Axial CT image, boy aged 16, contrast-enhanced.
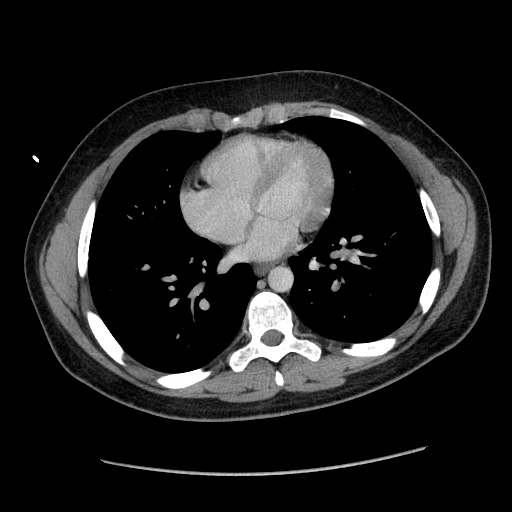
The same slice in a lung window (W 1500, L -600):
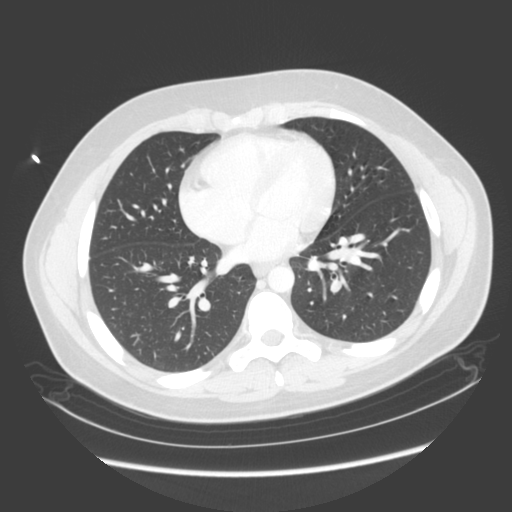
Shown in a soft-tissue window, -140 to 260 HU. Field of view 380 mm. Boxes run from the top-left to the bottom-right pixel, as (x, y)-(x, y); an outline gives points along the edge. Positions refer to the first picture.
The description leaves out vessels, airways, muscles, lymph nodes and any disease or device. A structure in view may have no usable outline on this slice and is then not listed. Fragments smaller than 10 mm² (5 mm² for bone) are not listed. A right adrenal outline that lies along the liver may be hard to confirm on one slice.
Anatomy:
[{"structure": "spinal canal", "location": ["(262, 330)-(280, 345)"]},
{"structure": "right lung", "location": ["outline (172, 130) (195, 134) (216, 132) (219, 135) (216, 141) (193, 157) (185, 170) (177, 197) (179, 211) (194, 234) (219, 247) (221, 256) (215, 266) (217, 275) (227, 273) (237, 264) (248, 264) (256, 278) (241, 323) (231, 340) (205, 364) (187, 371) (161, 371) (131, 355) (100, 315) (88, 274) (94, 220) (108, 183) (123, 160) (142, 141) (159, 132) with a hole (204, 258) (208, 263) (206, 274) (200, 269) with a hole (144, 263) (152, 268) (146, 272) (135, 269) with a hole (170, 273) (179, 278) (174, 283) (177, 287) (173, 292) (167, 288) (166, 282) (159, 280) (160, 276) with a hole (201, 279) (208, 280) (201, 295) (209, 301) (210, 308) (204, 311) (196, 305) (196, 323) (193, 325) (189, 299) (185, 296) with a hole (174, 296) (180, 300) (171, 308) (167, 303)"], "area": "134.4 cm²"},
{"structure": "left lung", "location": ["outline (308, 116) (344, 120) (376, 136) (409, 175) (429, 229) (431, 263) (413, 310) (397, 328) (372, 341) (343, 341) (322, 335) (298, 316) (290, 302) (294, 272) (289, 260) (313, 242) (332, 211) (336, 188) (332, 161) (324, 148) (306, 133) (282, 126) (295, 118) with a hole (356, 233) (364, 235) (357, 244) (364, 251) (378, 255) (361, 259) (370, 270) (339, 261) (337, 270) (322, 268) (321, 276) (306, 268) (313, 255) (319, 261) (329, 262) (327, 254) (338, 247) (339, 239) with a hole (341, 274) (347, 286) (333, 292) (329, 288) (331, 281)"], "area": "112.9 cm²"},
{"structure": "heart", "location": ["outline (242, 135) (292, 136) (320, 149) (331, 164) (333, 190) (327, 218) (307, 245) (287, 257) (265, 262) (247, 259) (227, 245) (197, 234) (182, 212) (182, 192) (193, 171) (222, 142)"], "area": "83.1 cm²"},
{"structure": "esophagus", "location": ["(254, 265)-(266, 277)"]},
{"structure": "bones", "location": ["outline (92, 204) (94, 206) (94, 214) (87, 249) (86, 266) (85, 271) (82, 275) (80, 274) (78, 269) (78, 244) (83, 221) (88, 212) (89, 207)", "outline (90, 313) (97, 316) (102, 321) (121, 348) (121, 363) (116, 361) (109, 355) (97, 340) (88, 321) (87, 316)", "(158, 370)-(208, 388)", "outline (261, 292) (271, 292) (284, 302) (291, 315) (292, 335) (298, 340) (311, 342) (319, 348) (319, 358) (316, 361) (295, 351) (289, 351) (277, 361) (263, 356) (255, 357) (242, 370) (233, 370) (229, 362) (231, 356) (246, 347) (251, 341) (248, 311) (253, 298) with a hole (271, 328) (279, 330) (285, 336) (279, 345) (267, 346) (259, 339) (266, 330)", "(234, 118)-(237, 121)", "(275, 372)-(283, 385)", "outline (332, 109) (354, 116) (359, 119) (361, 123) (341, 117) (331, 116) (330, 114)", "(344, 339)-(394, 356)", "outline (422, 191) (430, 199) (438, 216) (438, 234) (431, 228) (426, 217) (420, 197)", "outline (434, 270) (437, 270) (439, 272) (439, 282) (430, 306) (426, 311) (424, 311) (423, 306) (420, 302) (420, 296) (426, 281)"]},
{"structure": "skin surface", "location": ["outline (289, 70) (332, 72) (381, 90) (418, 116) (471, 168) (485, 194) (491, 225) (487, 294) (472, 328) (447, 351) (380, 389) (327, 407) (262, 419) (170, 419) (119, 403) (75, 378) (62, 366) (48, 342) (24, 273) (24, 252) (30, 228) (72, 152) (106, 116) (143, 94) (181, 84)"]}]